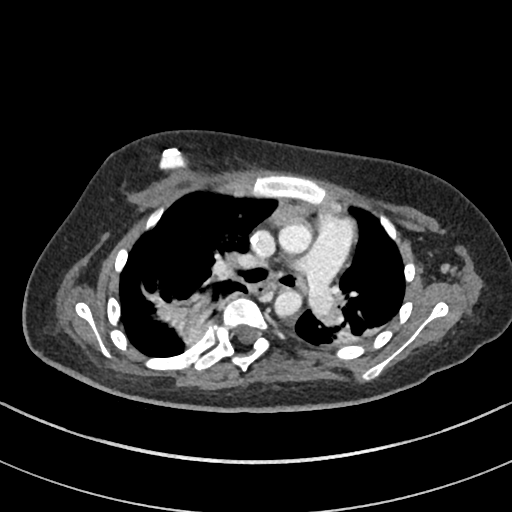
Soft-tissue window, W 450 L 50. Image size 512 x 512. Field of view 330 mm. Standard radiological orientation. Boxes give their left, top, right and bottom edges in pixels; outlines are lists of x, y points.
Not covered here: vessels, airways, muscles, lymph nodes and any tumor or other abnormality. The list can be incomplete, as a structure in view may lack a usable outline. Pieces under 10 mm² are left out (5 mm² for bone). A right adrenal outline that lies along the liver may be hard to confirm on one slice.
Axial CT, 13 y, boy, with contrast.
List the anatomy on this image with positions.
Right lung: outline (196, 192) (259, 201) (261, 220) (247, 235) (245, 251) (220, 251) (217, 248) (212, 251) (209, 276) (187, 297) (171, 296) (166, 299) (159, 287) (151, 291) (140, 283) (142, 295) (153, 305) (150, 317) (172, 330) (183, 344) (182, 351) (175, 355) (147, 355) (131, 342) (126, 332) (120, 276) (137, 242) (156, 226) (174, 203); left=215, top=282, right=243, bottom=293
Spinal canal: left=236, top=325, right=255, bottom=344
Esophagus: left=251, top=281, right=269, bottom=295
Thymus: outline (283, 204) (308, 205) (311, 208) (311, 210) (309, 213) (296, 215) (289, 218) (282, 225) (273, 225) (270, 223) (269, 220) (278, 208)
Left lung: outline (306, 310) (309, 310) (324, 326) (336, 326) (339, 328) (335, 334) (335, 337) (329, 343) (321, 343) (315, 345) (302, 339) (296, 333) (296, 322); outline (354, 208) (371, 213) (395, 243) (403, 263) (405, 280) (403, 300) (397, 313) (387, 322) (367, 328) (359, 335) (354, 334) (349, 325) (344, 323) (342, 309) (347, 300) (340, 286) (340, 277) (351, 263) (358, 240) (358, 226) (351, 213)
Bones: outline (80, 302) (84, 303) (89, 308) (99, 338) (108, 352) (109, 357) (102, 352) (97, 336) (89, 322) (78, 315) (75, 310) (76, 305); left=107, top=298, right=119, bottom=324; left=110, top=330, right=126, bottom=350; left=115, top=250, right=127, bottom=271; left=146, top=210, right=162, bottom=227; outline (215, 325) (219, 328) (226, 328) (228, 340) (233, 349) (233, 353) (231, 355) (225, 355) (208, 367) (204, 367) (202, 369) (196, 369) (194, 362) (191, 362) (187, 366) (180, 369) (154, 369) (146, 364) (153, 358) (170, 358) (182, 354) (203, 337) (209, 326) (213, 327) with a hole (214, 330) (216, 331) (220, 341) (219, 344) (199, 359) (197, 357) (198, 355) (213, 343); left=224, top=298, right=266, bottom=328; outline (259, 338) (265, 339) (268, 345) (257, 357) (247, 365) (245, 370) (243, 370) (238, 364) (234, 363) (233, 359) (236, 357) (241, 358) (250, 356) (256, 350) (254, 344); left=254, top=176, right=325, bottom=203; left=337, top=346, right=363, bottom=359; outline (439, 302) (443, 302) (448, 307) (447, 313) (443, 316) (435, 317) (426, 323) (417, 335) (390, 359) (376, 375) (372, 376) (374, 374) (374, 372) (372, 371) (367, 375) (368, 378) (365, 378) (363, 376) (366, 372) (386, 360) (409, 340) (429, 317) (434, 307); left=374, top=331, right=391, bottom=348; left=381, top=217, right=395, bottom=238; left=400, top=302, right=412, bottom=323; left=404, top=264, right=414, bottom=281
Skin surface: outline (177, 129) (229, 132) (383, 158) (441, 178) (477, 208) (510, 252) (510, 327) (461, 363) (415, 387) (360, 405) (316, 411) (260, 414) (173, 409) (117, 397) (53, 369) (32, 351) (22, 327) (24, 294) (38, 258) (94, 174) (113, 152) (149, 134)